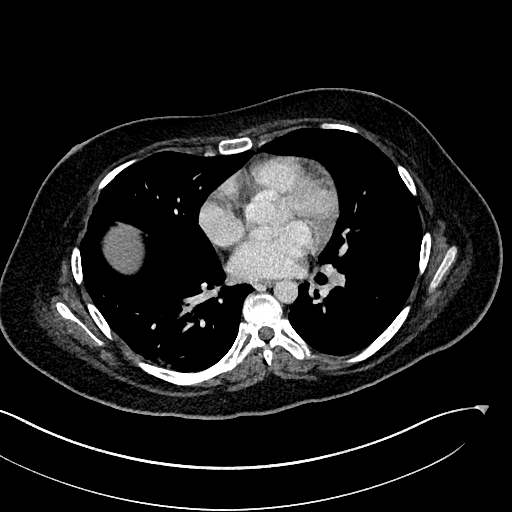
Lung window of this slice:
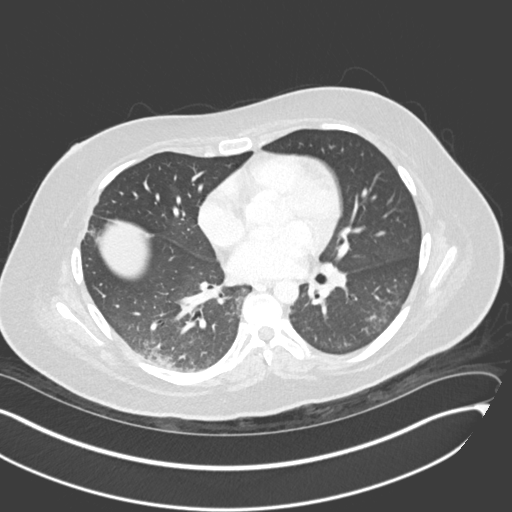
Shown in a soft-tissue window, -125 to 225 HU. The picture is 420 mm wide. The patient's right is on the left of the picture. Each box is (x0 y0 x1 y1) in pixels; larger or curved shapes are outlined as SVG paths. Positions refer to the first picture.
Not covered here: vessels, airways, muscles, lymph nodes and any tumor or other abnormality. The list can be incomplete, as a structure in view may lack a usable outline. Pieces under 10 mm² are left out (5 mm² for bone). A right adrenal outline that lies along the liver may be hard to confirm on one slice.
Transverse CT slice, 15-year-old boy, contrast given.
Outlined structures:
Spinal canal: outline M262 326H269L272 328L273 336L270 339L263 340L259 338L258 330Z
Right lung: outline M164 150L203 156L253 152L242 167L207 197L199 210L198 223L220 260L225 274L224 284H248L252 290L243 301L233 343L218 361L198 371H178L133 351L110 327L83 282L79 246L100 192L128 166Z with a hole M117 222L129 224L142 233L145 255L142 265L133 274L115 270L101 249L103 236Z with a hole M203 284L209 289L218 287L217 295L189 308L184 301L199 293Z
Left lung: outline M302 128L344 130L368 140L395 167L413 197L421 225L417 273L399 312L372 341L340 355L313 347L292 326L288 316L301 284H307L311 302L320 304L323 314L326 313L324 299L331 291L337 286L346 288V275L331 263L319 260L341 212L338 187L332 173L313 157L270 153L262 149L265 144Z with a hole M345 227L351 230L346 236L349 247L339 258L337 248L343 242L339 233Z; (316 275 325 282)
Heart: outline M271 155L298 156L321 164L335 189L337 221L307 275L260 281L236 279L225 271L198 217L207 198L234 172L251 160Z
Esophagus: (265 281 274 287)
Liver: outline M118 222L137 228L142 237L144 246L143 260L136 272L132 274L123 273L111 266L102 249L104 238L108 230L112 225Z
Bones: outline M59 302L62 303L100 343L97 342L80 324L72 319L65 318L58 311L56 306Z; outline M75 249L79 252L81 266V280L78 283L72 272L71 265L72 254Z; outline M89 304L92 305L100 313L106 322L109 328V337L100 329L90 314L88 309Z; outline M131 161V163L121 169L106 184L102 187L99 186L102 180L110 172Z; outline M266 294L279 304L281 310L279 319L286 320L302 340V344L283 328L280 330L282 335L301 349L302 358H297L279 344L271 346L270 340L274 336V330L268 325H262L257 330L258 337L264 343L262 346L252 347L231 369L196 383L186 385L173 383L149 373L140 365L142 363L181 373H198L207 370L232 347L240 325L249 323L244 316L246 301L252 296Z; outline M241 138H247L251 142L250 147L241 151L230 153H223L220 150L219 146L221 142Z; (264 349 272 364); (303 346 309 355); (329 124 355 131); outline M405 308H408V311L404 320L395 333L383 345L367 357L351 361L353 358L363 353L388 328Z; outline M399 167L403 168L411 178L415 189L414 193L410 190L400 175L398 169Z; outline M426 234H428L430 237V249L427 263L423 270L421 271L420 252L422 247V241Z
Skin surface: outline M314 88L362 90L404 108L433 135L489 207L501 238V274L485 314L461 339L347 395L262 415L192 419L124 411L84 397L30 365L1 335V271L38 190L70 149L106 130L135 120L216 114Z